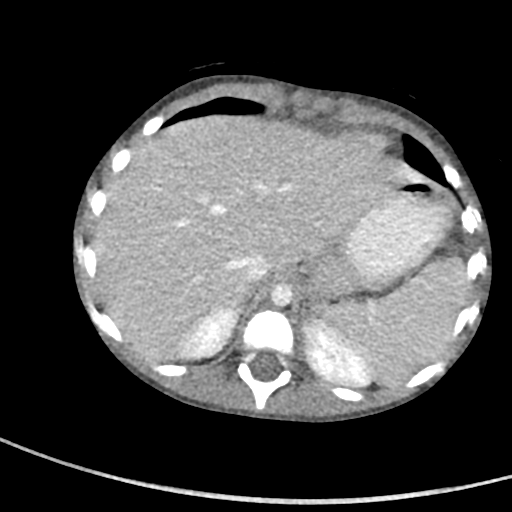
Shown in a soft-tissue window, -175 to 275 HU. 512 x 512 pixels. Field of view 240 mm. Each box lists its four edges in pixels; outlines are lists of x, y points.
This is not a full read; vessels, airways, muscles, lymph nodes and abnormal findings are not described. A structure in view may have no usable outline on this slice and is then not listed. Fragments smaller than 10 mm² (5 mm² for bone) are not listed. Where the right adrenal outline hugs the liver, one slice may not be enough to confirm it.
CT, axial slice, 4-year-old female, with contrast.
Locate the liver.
Outline (214, 116) (257, 118) (301, 128) (392, 158) (424, 178) (395, 184) (325, 249) (290, 267) (274, 269) (261, 254) (245, 257) (240, 263) (244, 285) (209, 307) (182, 331) (175, 357) (151, 357) (123, 336) (104, 304) (96, 270) (98, 226) (114, 185) (143, 146) (177, 124).
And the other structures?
Vertebral canal: outline (262, 351) (269, 351) (273, 353) (279, 362) (277, 372) (274, 375) (266, 378) (256, 376) (251, 368) (252, 358) (257, 353)
Right lung: outline (219, 98) (233, 98) (236, 100) (245, 100) (257, 105) (260, 107) (260, 109) (258, 111) (250, 111) (247, 113) (216, 112) (206, 113) (204, 115) (196, 115) (193, 117) (186, 117) (184, 119) (174, 119) (177, 115) (185, 110) (197, 108)
Left lung: outline (407, 137) (413, 139) (420, 144) (431, 155) (443, 175) (444, 182) (442, 183) (432, 178) (408, 162) (406, 156) (405, 143) (405, 138)
Heart: outline (334, 125) (368, 125) (378, 127) (394, 134) (398, 138) (399, 142) (397, 147) (393, 150) (380, 150) (356, 145) (332, 137) (324, 131) (324, 128) (327, 126)
Spleen: outline (444, 256) (459, 257) (466, 270) (465, 295) (446, 347) (436, 358) (397, 385) (377, 383) (365, 349) (338, 326) (316, 315) (316, 307) (319, 304) (344, 303) (372, 306) (429, 263)
Stomach: outline (409, 181) (432, 184) (449, 199) (454, 220) (445, 237) (424, 260) (390, 285) (342, 294) (323, 289) (314, 276) (318, 261) (330, 254) (338, 256) (345, 236) (366, 210) (389, 191)
Pancreas: outline (312, 267) (312, 276) (315, 284) (322, 291) (337, 296) (336, 298) (324, 298) (319, 296) (312, 290) (309, 284) (309, 271)
Right adrenal: left=234, top=290, right=248, bottom=312
Left adrenal: left=300, top=303, right=313, bottom=322
Right kidney: outline (227, 302) (235, 303) (238, 306) (238, 312) (231, 335) (226, 343) (217, 352) (207, 357) (200, 359) (183, 357) (178, 351) (183, 333) (203, 314)
Left kidney: outline (309, 318) (317, 318) (327, 322) (348, 336) (363, 350) (371, 371) (371, 378) (366, 385) (362, 387) (339, 385) (326, 381) (315, 373) (308, 362) (304, 348) (303, 327)
Bone: left=76, top=245, right=95, bottom=277; left=89, top=191, right=109, bottom=215; outline (90, 304) (99, 314) (104, 314) (112, 320) (121, 335) (120, 341) (101, 329) (94, 321) (91, 314); left=112, top=149, right=132, bottom=172; left=143, top=116, right=163, bottom=135; left=154, top=365, right=185, bottom=376; outline (241, 363) (246, 364) (252, 377) (255, 380) (261, 382) (273, 381) (285, 370) (287, 370) (290, 373) (290, 376) (286, 383) (277, 387) (267, 397) (264, 406) (261, 409) (258, 409) (256, 407) (256, 401) (251, 388) (242, 379) (238, 372) (238, 368); outline (266, 310) (282, 314) (288, 321) (291, 328) (291, 351) (283, 354) (289, 364) (286, 368) (278, 359) (278, 357) (282, 354) (281, 351) (270, 347) (248, 347) (244, 341) (244, 329) (248, 322) (257, 313); left=245, top=354, right=254, bottom=361; left=332, top=387, right=362, bottom=401; left=406, top=362, right=443, bottom=387; left=444, top=165, right=461, bottom=187; left=453, top=304, right=478, bottom=336; left=461, top=206, right=480, bottom=232; left=467, top=251, right=485, bottom=279
Body surface (skin): outline (212, 74) (263, 75) (307, 86) (376, 96) (421, 117) (441, 134) (457, 155) (475, 188) (487, 222) (492, 253) (491, 284) (481, 321) (471, 341) (449, 370) (420, 395) (376, 414) (331, 422) (295, 422) (223, 413) (184, 403) (150, 386) (129, 371) (98, 335) (78, 294) (72, 265) (74, 219) (86, 182) (107, 149) (137, 117) (179, 86)